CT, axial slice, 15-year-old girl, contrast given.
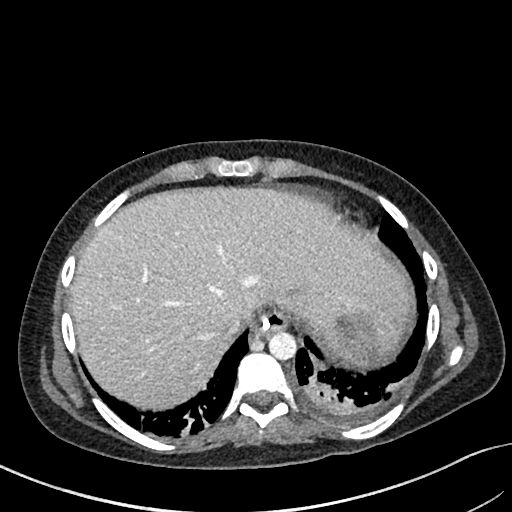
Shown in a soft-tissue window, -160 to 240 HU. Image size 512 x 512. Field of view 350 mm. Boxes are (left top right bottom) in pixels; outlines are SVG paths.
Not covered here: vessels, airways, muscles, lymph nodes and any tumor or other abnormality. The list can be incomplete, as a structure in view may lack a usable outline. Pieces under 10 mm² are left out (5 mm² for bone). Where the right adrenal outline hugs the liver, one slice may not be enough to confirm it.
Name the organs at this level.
Liver, right lung, spinal canal, esophagus, left lung and spleen.
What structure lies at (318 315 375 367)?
Spleen.
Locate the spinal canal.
At (250 389 275 408).
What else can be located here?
Liver: outline M212 187L267 188L303 196L324 206L344 226L382 250L400 272L408 295L405 327L394 349L376 360V329L366 314L344 315L312 333L288 309L275 302H267L251 314L205 382L181 403L154 409L136 405L107 391L82 358L72 320L71 286L82 253L94 234L127 205L157 194Z; about 225.1 cm² on this slice
Right lung: outline M244 333L247 335L248 350L237 367L236 380L229 401L214 421L210 423L205 421L202 428L195 432L186 427L176 436H167L139 430L113 411L100 397L95 387L144 411L171 409L206 388L223 355Z; about 20.5 cm² on this slice
Esophagus: (250 307 288 339); about 4.1 cm² on this slice
Left lung: outline M306 337L310 338L314 342L319 349L321 356H311L312 372L307 379V382L301 384L298 381L296 375L295 357L297 351L303 346L304 339Z; outline M384 213L405 231L421 259L427 303L425 338L416 366L389 386V396L359 406L347 397L340 398L339 392L323 381L321 375L332 367L364 372L388 364L407 341L417 313L412 280L399 259L378 235L379 220Z; about 27.4 cm² on this slice
Skeleton: (61 257 74 286); (61 313 75 351); outline M95 399L99 400L119 419L131 428L153 440L173 447L171 449H154L145 446L124 435L103 417L93 401Z; outline M121 194H125L126 196L124 200L106 219L100 224L96 225V218L109 203Z; (217 160 251 175); outline M255 353L265 354L276 361L283 374L285 384L291 392L292 402L282 392L276 389L273 391L268 389H259L251 392L247 391L242 394L233 411L224 417L223 416L230 404L234 391L239 384L240 364L245 357Z; outline M243 403L247 404L260 414L269 413L279 403H284L287 406V411L284 414L276 416L271 419L265 426L261 427L251 416L244 415L240 411V406Z; outline M399 405H401L402 407L397 417L386 428L375 435L366 438H353L346 437L343 434V432L374 422Z; outline M381 197L392 204L402 214L407 223L406 227L401 225L386 210L380 201Z; (423 252 437 278); (427 305 439 347); (450 347 461 364)
Outer skin contour: outline M253 139L308 142L345 150L388 168L422 193L465 249L495 307L505 348L503 369L497 382L478 399L393 441L357 453L280 467H153L99 455L60 439L41 423L32 410L18 366V337L26 299L42 252L55 227L95 182L136 158L193 142Z